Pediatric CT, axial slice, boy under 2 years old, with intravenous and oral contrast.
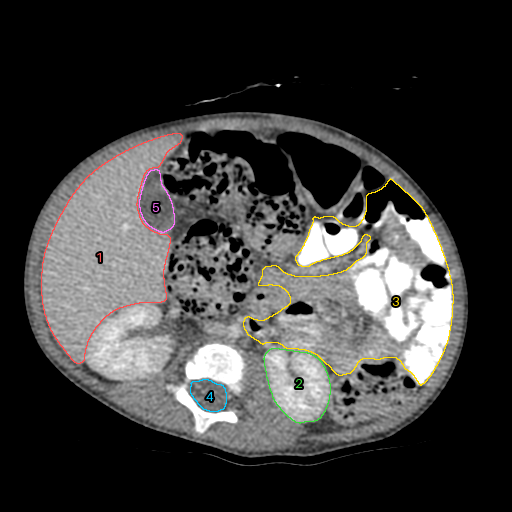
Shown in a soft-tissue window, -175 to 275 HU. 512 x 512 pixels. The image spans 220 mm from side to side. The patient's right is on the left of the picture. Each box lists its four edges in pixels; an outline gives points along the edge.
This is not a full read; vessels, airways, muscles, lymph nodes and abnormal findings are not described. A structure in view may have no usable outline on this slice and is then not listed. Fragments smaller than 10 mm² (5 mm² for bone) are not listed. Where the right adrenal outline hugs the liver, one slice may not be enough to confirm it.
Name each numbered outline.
1: liver
2: left kidney
3: small intestine
4: spinal canal
5: gallbladder
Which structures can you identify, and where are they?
Spinal canal: outline (202, 379) (208, 379) (217, 384) (223, 385) (226, 392) (226, 403) (223, 409) (218, 411) (209, 411) (203, 409) (193, 398) (190, 393) (190, 383) (192, 381) (198, 381). Liver at outline (172, 133) (182, 135) (180, 143) (166, 153) (158, 167) (146, 171) (136, 204) (147, 227) (170, 237) (163, 270) (166, 299) (135, 303) (111, 312) (91, 334) (84, 360) (76, 363) (50, 330) (42, 304) (42, 262) (52, 230) (72, 194) (95, 169) (129, 148). The gallbladder is at outline (154, 169) (159, 170) (161, 183) (169, 195) (174, 213) (173, 226) (164, 232) (158, 231) (149, 226) (143, 219) (139, 207) (139, 199) (144, 180) (148, 172). Duodenum at outline (262, 287) (275, 287) (281, 289) (286, 294) (288, 302) (265, 317) (258, 318) (252, 315) (246, 309) (245, 305) (247, 295) (251, 291). The small intestine is at outline (390, 178) (427, 215) (445, 257) (452, 284) (448, 340) (427, 380) (420, 385) (395, 357) (363, 358) (350, 373) (338, 375) (310, 351) (286, 348) (277, 342) (262, 344) (248, 335) (243, 326) (245, 317) (263, 320) (290, 302) (288, 293) (280, 286) (258, 285) (262, 269) (276, 265) (295, 276) (319, 276) (345, 270) (365, 254) (370, 237) (365, 234) (347, 253) (301, 266) (295, 256) (304, 244) (312, 218) (333, 216) (343, 224) (357, 225) (366, 210) (366, 195) (380, 189). Large intestine: outline (253, 128) (287, 129) (337, 144) (375, 165) (386, 180) (365, 194) (364, 213) (356, 224) (344, 223) (334, 215) (313, 215) (301, 246) (291, 257) (277, 262) (262, 261) (256, 280) (245, 295) (243, 307) (233, 323) (199, 320) (172, 307) (167, 298) (165, 268) (172, 241) (170, 232) (177, 220) (173, 199) (162, 180) (164, 163) (167, 155) (191, 131) (200, 130) (212, 135) (221, 129); outline (386, 359) (400, 363) (403, 370) (419, 387) (418, 392) (395, 412) (379, 421) (367, 421) (356, 425) (342, 425) (335, 422) (328, 412) (331, 389) (335, 381) (352, 374) (366, 360). Right kidney: outline (141, 304) (158, 306) (162, 315) (161, 322) (155, 327) (136, 327) (125, 333) (122, 341) (134, 336) (148, 340) (176, 333) (181, 337) (175, 352) (163, 368) (146, 377) (116, 380) (102, 375) (87, 361) (87, 352) (93, 336) (111, 316). Left kidney at outline (271, 348) (307, 352) (322, 362) (329, 378) (330, 394) (325, 411) (320, 418) (314, 421) (295, 422) (276, 404) (269, 388) (263, 359) (265, 353). The bones are at outline (184, 385) (185, 390) (189, 396) (201, 410) (210, 413) (232, 411) (235, 414) (237, 420) (235, 422) (223, 420) (214, 421) (202, 432) (197, 431) (196, 421) (193, 412) (176, 398) (176, 393) (173, 389) (179, 388); outline (215, 343) (229, 346) (241, 357) (243, 367) (241, 370) (241, 378) (237, 382) (239, 390) (235, 390) (226, 383) (210, 377) (188, 379) (186, 375) (187, 363) (194, 359) (194, 356) (200, 348). The skin surface is at outline (226, 113) (291, 116) (325, 124) (354, 136) (398, 166) (424, 194) (449, 231) (461, 263) (466, 290) (466, 320) (459, 354) (435, 398) (413, 420) (390, 435) (311, 455) (270, 453) (249, 456) (237, 453) (155, 429) (127, 417) (69, 379) (40, 346) (26, 307) (26, 257) (36, 221) (57, 186) (82, 161) (129, 134) (161, 124).